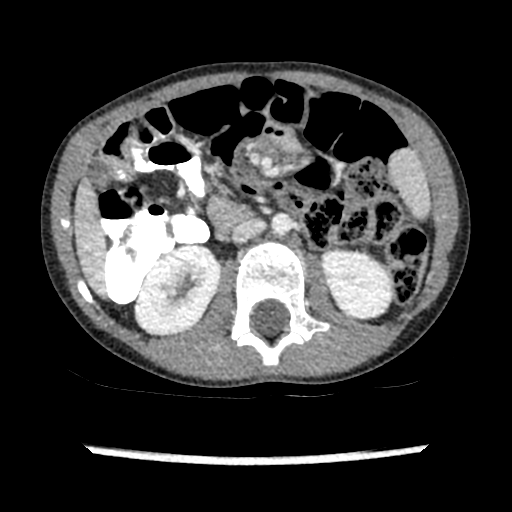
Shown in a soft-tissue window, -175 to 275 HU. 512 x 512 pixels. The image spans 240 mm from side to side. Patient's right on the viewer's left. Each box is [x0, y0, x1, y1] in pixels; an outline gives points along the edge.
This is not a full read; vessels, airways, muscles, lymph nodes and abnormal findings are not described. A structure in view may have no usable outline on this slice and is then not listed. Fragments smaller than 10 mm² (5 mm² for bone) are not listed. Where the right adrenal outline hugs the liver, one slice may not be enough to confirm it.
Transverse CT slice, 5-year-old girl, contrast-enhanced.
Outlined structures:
The liver is at outline 83,176 91,184 96,196 98,224 104,246 102,262 104,300 87,283 76,255 74,199 79,182; about 5.8 cm² on this slice. The gallbladder is at [85, 157, 110, 186]; about 1.3 cm² on this slice. The small intestine is at outline 161,103 166,107 175,130 189,139 206,161 226,169 234,168 243,144 264,134 268,121 291,126 299,142 314,157 289,175 277,200 266,196 244,196 227,181 212,176 209,179 213,188 211,192 203,202 196,201 190,198 184,181 168,170 149,172 126,183 114,183 109,162 97,153 99,146 117,124; about 22.8 cm² on this slice. Large intestine: outline 140,183 178,200 198,203 211,237 206,243 182,243 165,253 141,281 134,300 126,305 117,305 109,300 106,293 105,239 100,226 97,191; outline 254,74 361,96 382,107 403,129 410,145 398,147 389,154 387,174 400,201 430,239 426,270 410,303 404,306 396,303 392,278 384,254 377,245 335,244 326,249 311,250 300,224 278,206 291,175 316,156 313,147 295,127 266,120 259,137 238,147 230,168 212,159 182,133 164,102 187,92; about 74.2 cm² on this slice. Right kidney: outline 193,244 210,249 220,264 221,273 215,293 199,320 189,329 174,335 151,335 139,326 135,316 140,288 163,257 181,246; about 12.6 cm² on this slice. The duodenum is at outline 213,195 220,195 235,202 244,204 256,214 254,217 238,223 232,229 228,243 223,243 217,239 214,234 214,228 206,214 206,205 208,199; about 3.1 cm² on this slice. Spinal canal: [250, 299, 290, 335]. Left kidney: outline 333,250 367,255 384,268 390,280 392,296 387,309 381,315 357,319 346,315 337,306 330,292 321,260 322,254; about 8.2 cm² on this slice. The spleen is at [388, 147, 430, 221]; about 4.6 cm² on this slice. Skeleton at [78, 282, 90, 300]; outline 267,242 287,247 300,260 305,311 314,320 328,326 302,343 287,345 273,365 266,364 254,347 240,345 232,337 240,262 250,249 with a hole 270,297 284,303 290,313 290,331 272,348 249,329 252,306. Outer skin contour: outline 277,62 311,62 344,70 393,90 428,115 453,151 466,187 469,242 463,269 447,303 430,327 403,352 361,375 319,385 264,383 232,388 200,388 170,381 122,359 101,345 79,324 56,291 44,259 40,226 42,194 48,170 60,144 75,125 93,111 140,86 197,66.